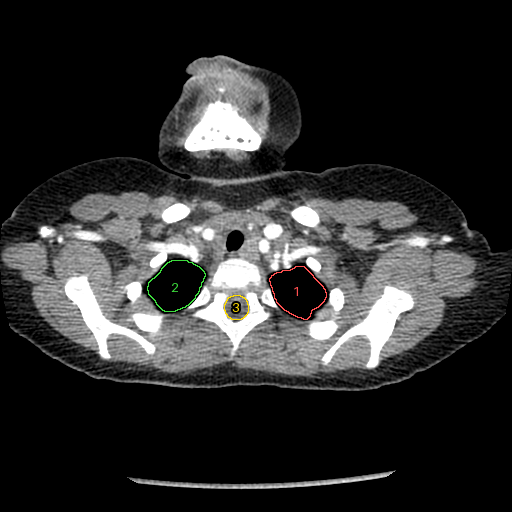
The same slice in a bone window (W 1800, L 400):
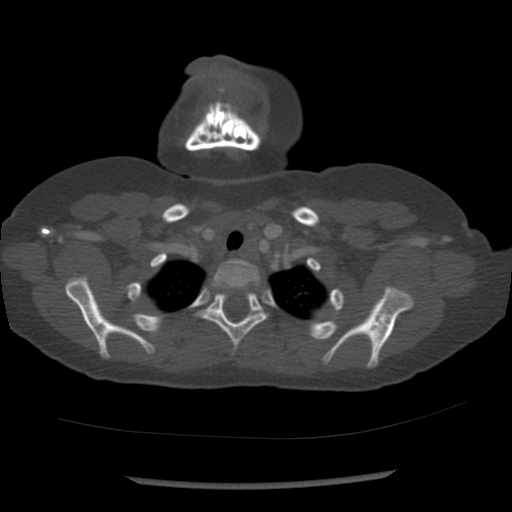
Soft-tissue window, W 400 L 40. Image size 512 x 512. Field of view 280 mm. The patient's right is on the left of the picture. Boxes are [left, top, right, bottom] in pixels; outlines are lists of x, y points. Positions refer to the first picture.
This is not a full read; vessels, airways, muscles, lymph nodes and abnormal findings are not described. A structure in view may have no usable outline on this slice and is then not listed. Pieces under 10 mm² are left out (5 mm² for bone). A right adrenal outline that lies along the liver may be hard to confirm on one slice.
CT, axial slice, 5-year-old male, with intravenous and oral contrast.
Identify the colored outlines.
1: left lung
2: right lung
3: spinal canal
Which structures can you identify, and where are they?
Spinal canal: [224, 295, 248, 319]. The right lung is at [147, 260, 205, 311]. Left lung: [269, 266, 326, 319]. Esophagus at [237, 249, 257, 259]. Skeleton: outline 80,276 85,276 101,315 112,324 131,330 151,343 154,346 153,353 148,353 140,343 132,337 122,333 111,332 107,335 105,340 109,357 102,356 99,352 99,346 95,336 84,321 80,309 65,292 65,286 68,281; [126, 282, 141, 301]; [133, 313, 159, 333]; [149, 252, 167, 267]; [162, 203, 189, 222]; outline 218,103 226,106 221,109 223,112 229,111 234,114 257,135 259,142 254,149 224,146 192,150 187,147 186,142 190,136 204,120 210,109; [191, 287, 209, 307]; outline 251,292 256,295 263,312 267,316 263,321 256,324 247,332 234,349 234,345 229,336 215,322 195,315 198,311 207,307 214,300 214,296 217,293 222,293 226,297 223,303 223,310 226,317 233,322 239,322 247,315 254,313 251,311 246,297 247,294; [212, 259, 260, 288]; [262, 289, 275, 306]; [292, 206, 318, 226]; [306, 258, 320, 271]; [310, 320, 336, 340]; outline 386,286 409,294 412,298 413,305 398,314 391,334 379,351 377,363 372,367 368,367 367,365 370,358 371,346 370,340 365,334 350,336 336,349 329,361 325,363 322,359 323,356 341,336 360,324 369,315 376,302 384,293; [330, 288, 344, 311]. Outer skin contour: outline 210,56 225,56 271,70 291,85 301,115 299,132 289,151 289,160 296,168 316,171 368,163 404,170 444,192 493,246 510,249 510,298 499,319 478,338 435,365 402,381 357,391 260,385 180,388 110,381 72,369 22,337 13,328 1,298 1,222 34,188 68,168 102,158 151,157 157,149 163,122 182,89 188,70 196,61.